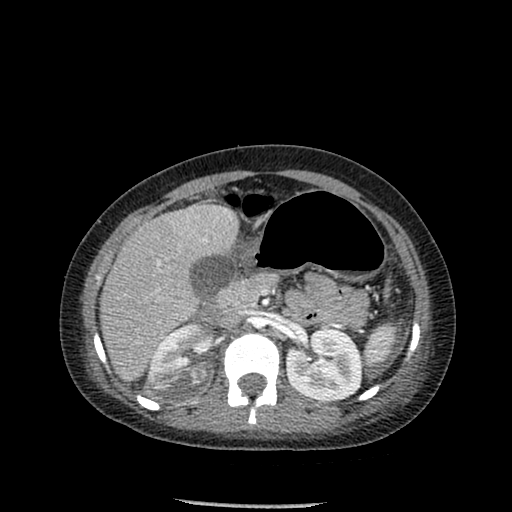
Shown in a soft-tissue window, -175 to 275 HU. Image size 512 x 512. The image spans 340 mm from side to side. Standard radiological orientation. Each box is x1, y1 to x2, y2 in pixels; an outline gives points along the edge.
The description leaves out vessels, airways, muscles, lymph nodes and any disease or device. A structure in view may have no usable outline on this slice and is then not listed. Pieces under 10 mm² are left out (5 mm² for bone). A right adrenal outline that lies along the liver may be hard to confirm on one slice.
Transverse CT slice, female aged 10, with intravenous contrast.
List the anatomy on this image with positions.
- Spinal canal: x1=239 y1=373 x2=266 y2=393
- Liver: outline [203, 204, 222, 206, 235, 215, 238, 223, 235, 242, 230, 250, 205, 251, 187, 264, 185, 280, 197, 302, 194, 316, 169, 330, 155, 345, 140, 376, 126, 381, 117, 374, 110, 361, 101, 325, 101, 297, 110, 270, 127, 240, 140, 226, 162, 214]
- Gallbladder: x1=187 y1=252 x2=236 y2=301
- Spleen: x1=365 y1=323 x2=395 y2=365
- Stomach: outline [314, 189, 327, 190, 351, 201, 376, 227, 385, 243, 386, 256, 382, 268, 375, 275, 363, 280, 347, 280, 309, 265, 290, 272, 255, 270, 252, 267, 254, 247, 271, 211, 290, 196]
- Pancreas: outline [260, 273, 277, 274, 279, 276, 279, 283, 272, 287, 265, 295, 261, 295, 254, 307, 248, 309, 229, 309, 215, 303, 215, 301, 231, 285]
- Duodenum: x1=198 y1=303 x2=219 y2=323; x1=236 y1=269 x2=248 y2=280
- Small intestine: outline [308, 271, 326, 275, 340, 284, 348, 284, 365, 290, 369, 296, 369, 313, 364, 324, 357, 329, 343, 325, 305, 327, 284, 316, 282, 310, 285, 306, 285, 292, 289, 288, 299, 287, 304, 281, 303, 275]
- Large intestine: x1=223 y1=190 x2=273 y2=219; x1=383 y1=276 x2=392 y2=307
- Right kidney: outline [188, 324, 201, 324, 213, 332, 212, 343, 196, 358, 211, 365, 213, 372, 211, 382, 204, 393, 185, 403, 157, 401, 146, 391, 152, 356, 168, 334]
- Left kidney: outline [322, 329, 335, 329, 346, 334, 359, 353, 361, 364, 359, 386, 352, 394, 337, 400, 308, 397, 298, 391, 287, 377, 288, 349, 297, 348, 308, 356, 314, 356, 316, 354, 311, 344, 311, 336]
- Skeleton: x1=94 y1=335 x2=105 y2=361; x1=137 y1=396 x2=159 y2=409; outline [245, 334, 259, 334, 277, 349, 279, 362, 275, 384, 276, 400, 273, 405, 256, 404, 256, 400, 267, 384, 267, 380, 263, 374, 253, 371, 240, 376, 236, 383, 241, 395, 246, 397, 247, 403, 237, 406, 231, 406, 228, 403, 229, 380, 224, 369, 225, 352, 234, 340]; x1=248 y1=410 x2=256 y2=423; x1=360 y1=386 x2=378 y2=399; x1=410 y1=324 x2=419 y2=350
- Outer skin contour: outline [256, 144, 318, 148, 346, 157, 375, 172, 413, 207, 445, 262, 455, 302, 455, 339, 447, 369, 422, 411, 382, 439, 344, 449, 309, 451, 205, 449, 171, 443, 139, 433, 101, 413, 81, 394, 68, 372, 60, 343, 62, 288, 74, 252, 93, 223, 124, 192, 165, 168, 209, 152]